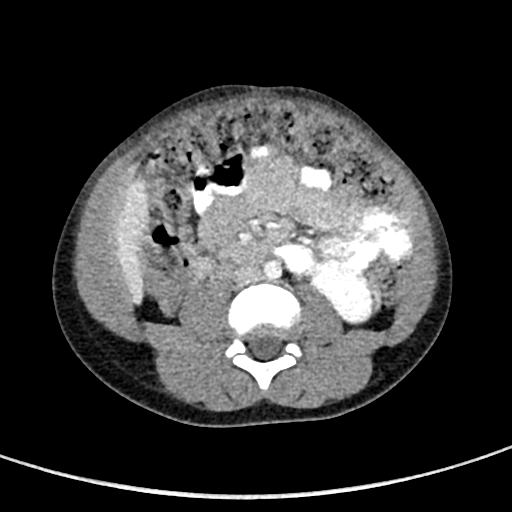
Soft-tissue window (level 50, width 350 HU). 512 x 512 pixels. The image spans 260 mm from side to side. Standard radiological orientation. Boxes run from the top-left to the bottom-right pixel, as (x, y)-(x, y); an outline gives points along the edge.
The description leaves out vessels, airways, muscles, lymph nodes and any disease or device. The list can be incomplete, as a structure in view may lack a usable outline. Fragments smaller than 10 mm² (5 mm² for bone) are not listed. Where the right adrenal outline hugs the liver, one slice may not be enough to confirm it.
Transverse CT slice, boy, 4 years old, with contrast.
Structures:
Liver at (117, 180)-(146, 302). The small intestine is at outline (262, 145) (276, 148) (311, 168) (324, 168) (335, 187) (349, 186) (363, 205) (384, 204) (399, 197) (409, 225) (411, 258) (392, 262) (381, 248) (360, 274) (342, 269) (323, 269) (305, 282) (297, 282) (281, 259) (271, 258) (262, 265) (240, 267) (234, 284) (217, 279) (214, 273) (218, 260) (198, 239) (190, 179) (203, 160) (219, 161) (237, 150). The large intestine is at outline (262, 98) (300, 104) (338, 124) (394, 178) (395, 194) (388, 201) (365, 204) (351, 186) (334, 185) (326, 167) (310, 166) (270, 144) (242, 147) (220, 159) (200, 160) (188, 184) (193, 199) (197, 241) (215, 258) (216, 267) (186, 288) (176, 316) (167, 317) (143, 290) (137, 252) (148, 214) (148, 195) (135, 171) (138, 163) (168, 130) (184, 120) (225, 104); (363, 250)-(403, 312). The left kidney is at (311, 270)-(371, 323). The bones are at outline (235, 340) (238, 340) (243, 345) (244, 351) (242, 354) (256, 362) (270, 362) (284, 355) (289, 355) (294, 358) (295, 363) (287, 368) (281, 369) (276, 372) (272, 376) (267, 388) (262, 389) (251, 373) (233, 362) (233, 356) (228, 357) (226, 355) (226, 351); outline (260, 284) (271, 284) (288, 291) (298, 303) (299, 314) (292, 318) (293, 320) (288, 327) (278, 327) (270, 322) (262, 322) (240, 334) (229, 323) (228, 318) (231, 304) (243, 290); (286, 344)-(300, 356). The skin surface is at outline (235, 83) (302, 86) (328, 94) (347, 105) (416, 173) (445, 230) (451, 255) (452, 290) (447, 316) (438, 336) (417, 365) (395, 386) (366, 405) (336, 417) (240, 427) (204, 427) (168, 419) (133, 403) (99, 380) (77, 357) (58, 322) (52, 294) (54, 255) (72, 204) (91, 172) (117, 144) (167, 105) (202, 88).